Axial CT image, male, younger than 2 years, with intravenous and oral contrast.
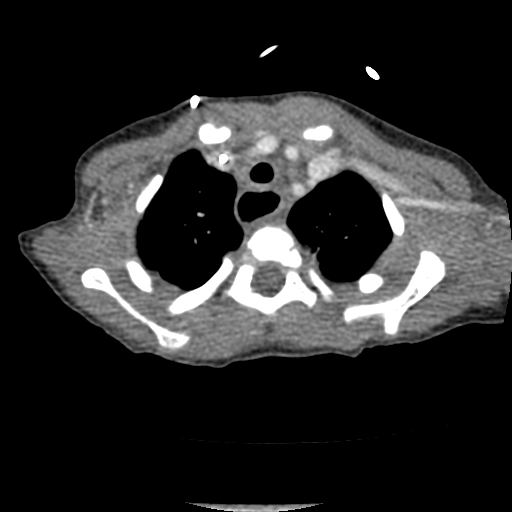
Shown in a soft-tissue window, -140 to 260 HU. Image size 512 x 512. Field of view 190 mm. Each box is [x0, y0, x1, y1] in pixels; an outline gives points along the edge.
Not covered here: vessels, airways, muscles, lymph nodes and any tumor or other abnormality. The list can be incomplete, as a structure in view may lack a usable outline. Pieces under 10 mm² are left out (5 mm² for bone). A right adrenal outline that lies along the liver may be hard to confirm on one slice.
Anatomy:
Spinal canal: [253, 263, 284, 293]. Right lung at outline 191,151 208,166 234,181 232,214 242,234 239,244 223,253 217,269 202,284 185,288 166,279 146,262 139,248 138,235 145,213 174,161. Left lung: outline 344,171 359,175 376,193 391,237 361,275 353,280 334,280 322,272 317,250 299,240 287,220 300,199 320,183. Esophagus at [235, 187, 284, 225]. The skeleton is at outline 91,268 101,269 105,273 111,286 119,296 140,315 170,332 185,335 188,337 188,339 182,345 177,347 162,345 159,342 156,333 151,327 146,322 133,315 117,299 103,290 90,288 83,284 81,277 84,272; [127, 261, 150, 291]; [136, 175, 162, 212]; outline 226,258 229,259 232,264 230,272 214,287 202,302 189,310 185,310 179,313 171,309 171,305 180,296 206,284 220,269; [199, 123, 230, 143]; outline 245,264 250,265 253,268 249,284 250,290 253,293 268,298 275,296 285,285 288,273 293,271 299,276 306,288 315,294 316,297 314,303 310,306 301,300 293,299 281,305 273,314 269,314 239,302 229,295 228,292 233,285 238,270; [247, 227, 301, 269]; [303, 125, 332, 140]; [310, 272, 325, 290]; outline 423,251 432,252 439,258 444,265 444,274 420,299 405,310 394,333 385,331 384,315 381,313 367,314 349,320 345,318 344,313 350,307 381,303 399,296 409,284; [360, 274, 381, 293]; [383, 195, 403, 235]. Outer skin contour: outline 289,91 311,91 339,97 451,150 466,160 510,205 510,210 507,210 511,231 511,281 507,300 510,306 500,316 429,339 357,354 272,357 222,366 197,366 140,353 119,343 67,306 29,262 23,248 26,235 65,209 72,195 78,162 98,140 129,123 191,98.